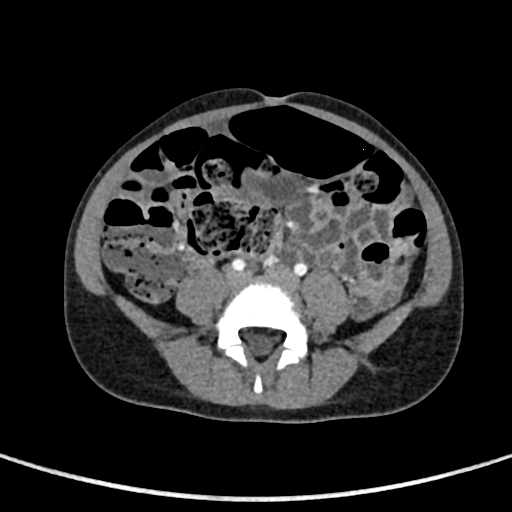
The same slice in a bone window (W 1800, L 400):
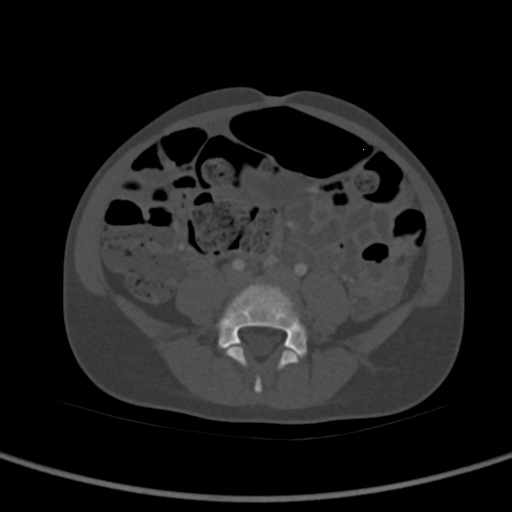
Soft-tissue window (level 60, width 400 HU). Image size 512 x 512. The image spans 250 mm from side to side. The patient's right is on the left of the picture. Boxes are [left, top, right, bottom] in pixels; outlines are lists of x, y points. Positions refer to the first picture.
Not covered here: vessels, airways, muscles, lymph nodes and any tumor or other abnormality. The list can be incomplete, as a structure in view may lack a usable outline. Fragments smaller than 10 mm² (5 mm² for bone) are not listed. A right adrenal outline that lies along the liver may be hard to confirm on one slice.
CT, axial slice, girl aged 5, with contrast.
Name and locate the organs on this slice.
The small intestine is at outline 190,125 206,127 209,135 192,161 196,185 187,211 180,220 174,208 170,188 166,184 156,183 146,188 140,178 132,175 122,177 122,174 129,161 142,148 172,130; [238, 186, 265, 203]; outline 333,180 343,180 365,204 389,210 402,201 407,185 411,186 413,202 425,215 427,234 410,269 394,261 392,246 382,237 373,237 361,246 355,277 341,275 328,267 289,263 283,258 284,244 293,228 293,222 285,215 285,207 310,193 316,184. Large intestine at outline 127,178 140,180 147,191 159,184 164,186 175,214 175,242 186,259 186,273 171,296 161,303 149,303 135,297 128,289 124,275 110,269 102,257 104,207 119,184; outline 272,104 287,104 321,116 363,136 387,153 403,171 405,187 401,198 395,206 388,208 364,201 342,177 318,180 290,172 270,176 248,170 236,196 246,202 278,209 280,226 275,244 262,257 244,253 219,258 202,255 194,251 185,238 185,219 198,188 193,168 196,157 210,136 228,134 230,115; outline 373,239 381,239 389,244 392,261 407,269 408,278 398,301 392,307 378,311 368,319 358,321 350,313 348,292 359,278 360,252 363,246. Urinary bladder: [244, 172, 301, 203]. Bones: outline 251,284 268,284 277,287 292,303 291,309 297,315 306,335 306,351 297,362 278,368 282,352 287,349 284,346 287,333 283,329 270,326 247,325 237,331 239,345 243,349 246,360 245,365 227,355 226,351 218,345 220,333 218,323 236,296; [254, 376, 261, 392]. Skin surface at outline 228,88 253,90 274,100 309,92 348,102 381,123 416,158 436,184 453,219 461,249 463,324 457,353 449,371 421,401 396,413 376,417 313,423 224,421 124,401 100,388 79,364 70,345 64,319 64,257 70,225 84,192 104,163 149,124 191,98.